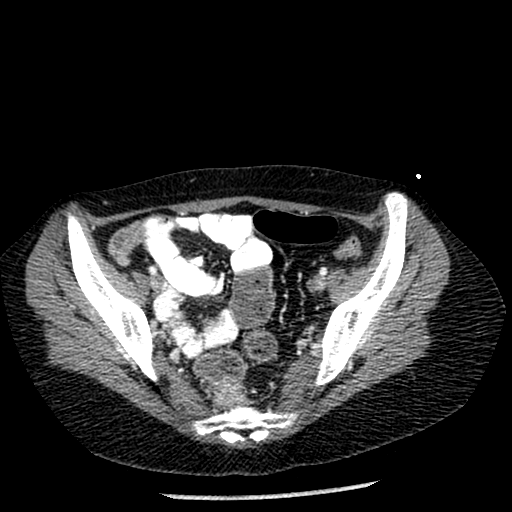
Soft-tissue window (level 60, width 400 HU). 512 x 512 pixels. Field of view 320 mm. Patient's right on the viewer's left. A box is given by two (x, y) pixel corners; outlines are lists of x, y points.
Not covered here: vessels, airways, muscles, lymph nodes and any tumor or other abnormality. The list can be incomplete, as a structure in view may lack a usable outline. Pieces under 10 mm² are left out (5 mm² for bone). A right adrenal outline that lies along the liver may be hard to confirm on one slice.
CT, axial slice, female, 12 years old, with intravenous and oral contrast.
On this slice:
[{"structure": "small intestine", "location": ["outline (153, 213) (184, 218) (209, 213) (250, 215) (253, 233) (270, 247) (270, 262) (234, 271) (231, 252) (224, 244) (210, 239) (201, 231) (196, 233) (184, 227) (174, 227) (169, 233) (184, 258) (203, 254) (202, 266) (208, 273) (219, 278) (224, 272) (220, 293) (206, 297) (187, 296) (180, 308) (199, 334) (225, 308) (238, 329) (229, 345) (212, 347) (190, 358) (157, 322) (152, 302) (168, 280) (142, 243) (143, 217)"], "area": "about 35.6 cm² on this slice"},
{"structure": "large intestine", "location": ["outline (139, 218) (142, 221) (142, 238) (131, 252) (129, 262) (127, 265) (121, 266) (115, 262) (109, 255) (107, 247) (108, 240) (110, 236) (119, 228)", "outline (218, 348) (232, 350) (241, 358) (244, 365) (244, 375) (239, 381) (226, 385) (215, 385) (203, 379) (194, 371) (192, 365) (200, 355)", "outline (266, 264) (271, 267) (272, 272) (271, 292) (274, 309) (262, 327) (276, 339) (278, 351) (271, 359) (256, 361) (248, 359) (244, 354) (241, 343) (244, 331) (233, 320) (229, 304) (235, 273)", "outline (259, 208) (273, 208) (304, 215) (330, 213) (337, 219) (338, 232) (332, 240) (324, 244) (309, 246) (279, 244) (266, 239) (254, 229) (252, 218) (255, 211)", "outline (352, 235) (356, 235) (359, 238) (363, 252) (362, 254) (357, 257) (348, 259) (341, 259) (336, 257) (334, 255) (334, 251) (339, 248) (348, 237)"], "area": "about 35.9 cm² on this slice"},
{"structure": "rectum", "location": ["outline (238, 382) (243, 382) (249, 400) (249, 404) (236, 404) (231, 407) (219, 409) (216, 408) (212, 402) (212, 393) (208, 385) (230, 386)"], "area": "about 3.2 cm² on this slice"},
{"structure": "skeleton", "location": ["outline (70, 216) (81, 226) (94, 259) (106, 279) (120, 294) (139, 306) (146, 317) (150, 332) (156, 332) (151, 339) (151, 365) (156, 376) (154, 380) (142, 371) (115, 338) (81, 290) (73, 271) (68, 239)", "outline (237, 407) (251, 408) (260, 414) (270, 412) (272, 414) (286, 416) (272, 419) (263, 419) (262, 421) (267, 424) (279, 424) (287, 420) (289, 420) (290, 423) (284, 427) (266, 427) (263, 425) (257, 425) (253, 427) (238, 428) (226, 425) (221, 429) (215, 429) (208, 433) (198, 433) (194, 425) (197, 422) (206, 420) (216, 415) (229, 413)", "(220, 431)-(244, 442)", "(250, 430)-(268, 441)", "outline (393, 193) (400, 194) (406, 200) (407, 210) (404, 257) (399, 277) (377, 310) (378, 313) (372, 318) (374, 321) (362, 332) (343, 368) (329, 381) (317, 384) (319, 366) (323, 359) (321, 344) (332, 312) (365, 286) (382, 257) (389, 230) (386, 200)"]},
{"structure": "outer skin contour", "location": ["outline (268, 164) (323, 167) (389, 180) (411, 188) (430, 206) (482, 263) (503, 302) (499, 332) (479, 379) (464, 402) (437, 424) (379, 449) (334, 463) (258, 477) (211, 478) (143, 471) (104, 459) (69, 430) (32, 379) (16, 344) (1, 297) (1, 253) (54, 203) (70, 194) (115, 188) (183, 170)"]}]